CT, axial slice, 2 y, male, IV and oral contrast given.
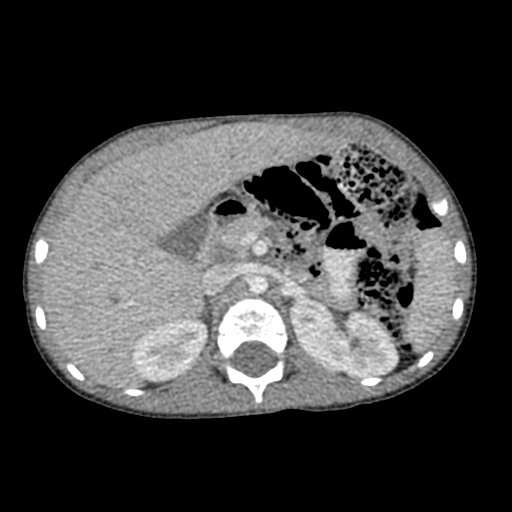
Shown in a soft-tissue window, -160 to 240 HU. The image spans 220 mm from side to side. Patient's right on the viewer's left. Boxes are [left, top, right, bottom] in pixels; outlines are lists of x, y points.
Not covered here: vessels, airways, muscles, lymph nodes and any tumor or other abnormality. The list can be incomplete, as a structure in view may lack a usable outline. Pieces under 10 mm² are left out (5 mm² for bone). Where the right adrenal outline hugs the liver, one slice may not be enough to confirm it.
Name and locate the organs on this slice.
| Label | Position |
|---|---|
| Spinal canal | outline 255,341 261,342 270,348 275,358 271,367 259,376 251,376 243,373 234,364 234,355 236,351 242,345 |
| Liver | outline 252,122 335,133 348,140 331,149 293,157 247,173 224,185 165,227 154,243 153,251 183,263 191,270 200,298 200,311 195,316 162,319 133,342 129,358 143,381 139,385 113,386 95,379 62,349 46,308 44,284 48,257 69,204 90,178 122,158 206,130 |
| Gallbladder | outline 197,209 204,209 210,220 207,236 197,255 193,259 185,261 173,257 163,251 159,246 159,242 164,233 176,222 |
| Spleen | outline 430,228 443,230 451,241 454,285 449,311 439,333 427,349 420,351 407,341 404,325 415,294 417,240 423,231 |
| Pancreas | outline 253,214 263,218 268,223 267,228 246,231 241,237 239,250 237,252 231,251 222,240 225,227 228,224 233,224 |
| Duodenum | outline 228,197 239,197 244,199 248,204 248,213 239,219 229,220 224,223 219,236 219,242 225,249 223,257 216,263 201,267 198,265 200,256 215,221 215,218 211,214 211,210 218,202 |
| Small intestine | outline 344,221 351,221 357,226 366,244 357,264 356,307 352,311 341,311 329,306 324,291 323,262 326,240 333,227 |
| Large intestine | outline 348,143 372,148 407,169 442,222 441,225 419,230 415,236 413,291 401,322 403,338 412,349 410,354 403,353 381,321 358,303 359,271 368,248 367,238 358,222 352,217 344,217 331,225 323,238 316,281 299,266 277,256 274,245 278,228 252,204 241,187 244,178 266,168 332,152 |
| Right kidney | outline 173,318 195,318 206,325 207,336 203,349 197,359 176,376 163,381 147,379 137,371 132,362 132,347 151,327 |
| Left kidney | outline 304,302 321,308 338,326 352,312 373,317 383,327 397,351 396,364 381,375 356,376 334,371 317,361 301,347 290,319 290,307 |
| Skeleton | [35, 240, 47, 262]; [36, 307, 45, 328]; [67, 364, 83, 379]; [128, 390, 139, 395]; outline 245,299 261,300 269,304 277,312 284,326 286,336 285,344 280,352 258,339 242,341 228,356 225,356 220,350 218,344 219,327 229,309; outline 280,362 282,365 281,377 278,380 271,381 266,384 261,392 261,400 258,402 256,401 255,395 245,384 240,382 233,382 230,380 227,370 228,367 230,367 248,377 258,378 274,368; [362, 377, 379, 385]; [418, 352, 432, 366]; [433, 200, 447, 214]; [452, 299, 462, 318]; [454, 241, 465, 262] |
| Outer skin contour | outline 324,111 366,114 394,127 429,158 455,194 475,247 476,285 467,329 450,359 411,389 364,405 329,411 288,410 205,419 154,418 119,411 90,401 62,383 41,357 30,333 23,297 23,265 33,226 66,172 104,140 149,122 216,115 |